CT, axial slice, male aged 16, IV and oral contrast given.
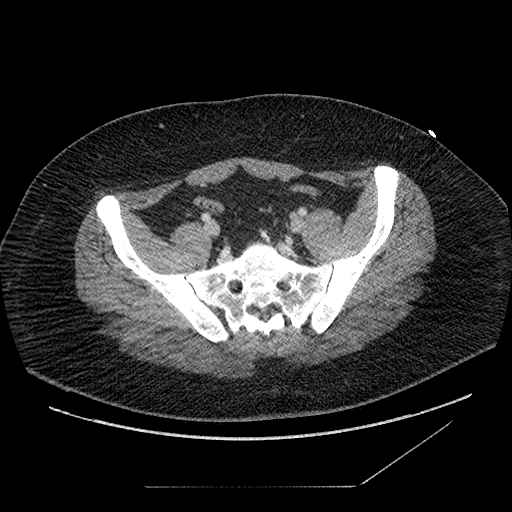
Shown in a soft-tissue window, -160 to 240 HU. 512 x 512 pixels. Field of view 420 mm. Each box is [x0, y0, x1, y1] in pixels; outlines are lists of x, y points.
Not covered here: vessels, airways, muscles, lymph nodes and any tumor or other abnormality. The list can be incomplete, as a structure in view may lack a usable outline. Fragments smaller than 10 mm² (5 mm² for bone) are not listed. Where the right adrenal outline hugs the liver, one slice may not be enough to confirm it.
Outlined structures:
- Large intestine: [194, 196, 224, 214]; [292, 183, 319, 195]; 4.0 cm²
- Bones: outline 380,166 392,168 397,173 391,229 368,260 335,317 322,331 313,327 310,314 297,329 291,330 292,323 287,314 273,303 262,308 252,304 245,311 262,322 279,314 283,320 280,328 266,333 258,329 249,331 241,325 234,331 225,311 208,305 227,334 221,340 208,339 158,290 119,258 96,209 106,196 117,201 130,245 136,255 158,274 187,275 210,270 220,263 239,258 252,246 267,246 301,266 316,268 359,253 369,241 378,213 374,172 with a hole 282,277 291,282 278,288 275,284 with a hole 233,280 242,283 239,293 228,288
- Skin surface: outline 259,94 325,96 360,104 402,120 433,135 499,195 509,215 511,271 509,295 491,348 433,379 364,407 319,417 261,423 184,423 146,417 85,399 33,375 26,367 14,338 2,295 0,241 36,175 74,141 121,116 167,104 228,100